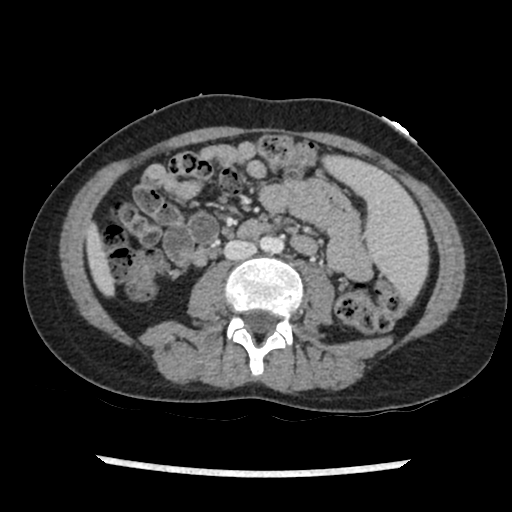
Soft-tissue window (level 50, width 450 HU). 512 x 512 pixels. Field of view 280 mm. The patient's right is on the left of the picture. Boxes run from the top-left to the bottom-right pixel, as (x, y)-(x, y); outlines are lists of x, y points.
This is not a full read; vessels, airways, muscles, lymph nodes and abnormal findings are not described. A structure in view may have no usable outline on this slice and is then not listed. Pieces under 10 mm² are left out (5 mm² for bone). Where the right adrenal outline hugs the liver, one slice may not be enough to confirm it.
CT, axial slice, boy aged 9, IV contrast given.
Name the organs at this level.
Liver, spleen, small intestine and large intestine.
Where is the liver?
Outline (92, 220) (96, 225) (97, 238) (113, 285) (113, 294) (111, 296) (105, 295) (100, 290) (94, 279) (89, 264) (86, 240) (88, 228); 3.1 cm².
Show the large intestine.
Outline (118, 197) (124, 199) (118, 210) (118, 217) (131, 240) (145, 247) (160, 247) (169, 261) (169, 271) (159, 278) (155, 296) (149, 301) (133, 300) (128, 296) (124, 287) (114, 281) (102, 248) (100, 231) (108, 222) (110, 202); (258, 132)-(318, 177); outline (380, 273) (388, 279) (399, 295) (411, 306) (408, 312) (386, 333) (363, 334) (340, 322) (336, 316) (335, 303) (351, 282) (372, 282); 26.6 cm².
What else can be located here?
Spleen: outline (325, 154) (346, 156) (382, 170) (405, 190) (416, 205) (425, 229) (428, 261) (421, 287) (412, 300) (401, 294) (372, 256) (366, 239) (368, 202) (321, 164) (320, 158); 20.9 cm²
Small intestine: outline (242, 140) (256, 144) (256, 156) (264, 163) (267, 172) (264, 177) (256, 180) (246, 176) (243, 193) (237, 197) (223, 195) (211, 178) (189, 203) (175, 203) (185, 217) (209, 210) (220, 225) (219, 236) (199, 244) (189, 265) (178, 267) (160, 244) (147, 245) (130, 235) (120, 217) (120, 210) (131, 199) (130, 189) (140, 181) (146, 166) (164, 164) (178, 152) (197, 151) (215, 143) (236, 146); (237, 218)-(275, 238); outline (307, 176) (327, 180) (339, 188) (355, 207) (361, 220) (365, 244) (376, 267) (369, 281) (348, 279) (329, 270) (325, 255) (326, 234) (300, 219) (270, 212) (262, 206) (258, 193) (263, 186) (282, 179); (288, 234)-(318, 257); 49.8 cm²
Bones: outline (257, 258) (274, 259) (290, 266) (301, 281) (301, 298) (287, 318) (291, 327) (291, 342) (267, 352) (262, 358) (263, 370) (254, 374) (250, 368) (247, 350) (228, 336) (230, 322) (234, 318) (240, 319) (254, 346) (260, 348) (285, 318) (261, 307) (236, 309) (226, 295) (226, 285) (233, 271)
Skin surface: outline (204, 94) (336, 100) (383, 116) (411, 135) (482, 221) (495, 245) (509, 288) (509, 298) (493, 349) (471, 380) (429, 403) (375, 413) (320, 413) (258, 399) (172, 403) (135, 399) (102, 389) (73, 372) (47, 347) (30, 317) (23, 285) (26, 244) (43, 203) (81, 159) (119, 129) (168, 104)